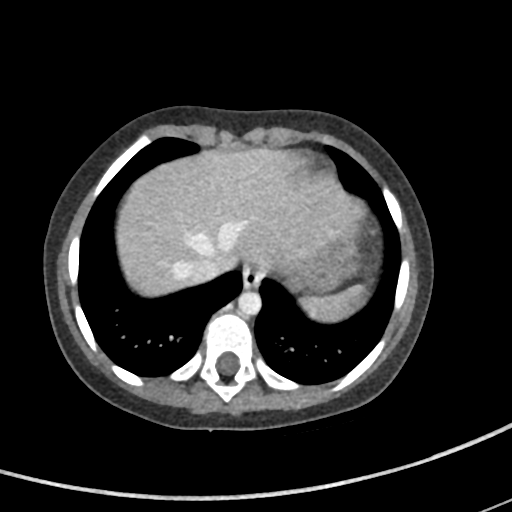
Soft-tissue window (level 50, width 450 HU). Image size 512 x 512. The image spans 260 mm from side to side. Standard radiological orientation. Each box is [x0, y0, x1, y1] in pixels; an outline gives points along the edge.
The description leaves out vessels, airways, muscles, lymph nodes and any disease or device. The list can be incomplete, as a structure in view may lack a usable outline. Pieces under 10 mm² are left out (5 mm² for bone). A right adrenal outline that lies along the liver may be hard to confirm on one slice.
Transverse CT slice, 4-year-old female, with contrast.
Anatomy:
Right lung: outline 161,138 185,140 197,149 161,161 144,171 117,200 111,215 110,232 119,282 132,296 141,300 156,300 203,286 229,272 239,275 241,288 209,316 194,353 182,365 163,375 139,375 112,359 94,336 82,308 78,287 80,241 88,215 102,191 136,154 with a hole 170,333 183,337 178,343 169,342 167,336; area 36.1 cm²
Liver: outline 274,149 286,150 281,171 292,191 316,192 335,180 345,194 363,204 365,216 356,236 329,243 289,267 271,267 245,260 221,271 213,262 205,261 196,266 187,285 165,293 144,295 129,282 120,256 118,222 126,198 143,177 162,166 211,150 234,153; area 60.7 cm²
Vertebral canal: outline 225,353 231,353 235,355 238,360 239,366 236,372 232,375 224,375 220,373 216,368 216,361 218,357
Esophagus: outline 247,262 258,263 266,268 266,271 258,286 254,289 246,289 244,287 243,265; area 1.3 cm²
Left lung: outline 329,146 348,155 376,183 397,230 400,260 393,306 379,340 343,375 323,383 308,384 275,371 258,347 254,326 262,308 262,282 270,279 282,286 310,321 334,325 349,319 368,304 384,271 385,238 380,220 364,198 345,188 328,153; area 29.1 cm²
Stomach: outline 355,239 360,247 360,264 357,273 354,277 344,279 331,291 316,294 296,293 290,290 278,275 279,270 290,269 332,244; area 7.3 cm²
Heart: outline 300,148 311,150 326,157 333,165 333,177 325,186 315,190 300,191 292,189 286,182 283,171 284,158 292,150; area 4.6 cm²
Spleen: outline 356,284 362,284 368,289 368,296 365,303 352,314 337,321 323,322 310,317 298,301 300,296 330,295; area 4.4 cm²
Bone: outline 76,237 78,239 78,265 77,275 73,283 69,275 68,254 72,240; [76, 306, 95, 350]; outline 143,136 145,136 149,140 149,142 141,147 95,195 94,193 98,184 110,166; [112, 366, 142, 385]; outline 198,353 201,357 200,364 198,368 189,377 186,379 179,380 173,379 171,377 174,372 185,365; outline 226,314 237,316 248,328 251,336 250,361 255,374 228,401 225,401 201,376 206,359 208,327 216,318 with a hole 227,350 233,351 239,357 240,368 235,376 238,383 236,386 215,384 218,379 214,366 216,358; outline 258,360 261,360 267,367 275,373 296,384 297,387 293,389 279,389 269,385 257,367 256,364; outline 382,341 383,346 369,367 353,381 342,388 335,390 334,388; [384, 189, 401, 227]; outline 404,261 406,261 408,264 408,285 403,301 398,308 396,307 396,288 398,284 400,269
Body surface (skin): outline 172,106 231,110 297,109 333,114 368,133 401,169 427,223 433,255 433,282 425,319 411,352 393,380 371,401 339,415 276,429 181,430 152,423 110,404 87,387 70,367 53,332 44,289 44,243 50,218 71,177 108,137 144,114